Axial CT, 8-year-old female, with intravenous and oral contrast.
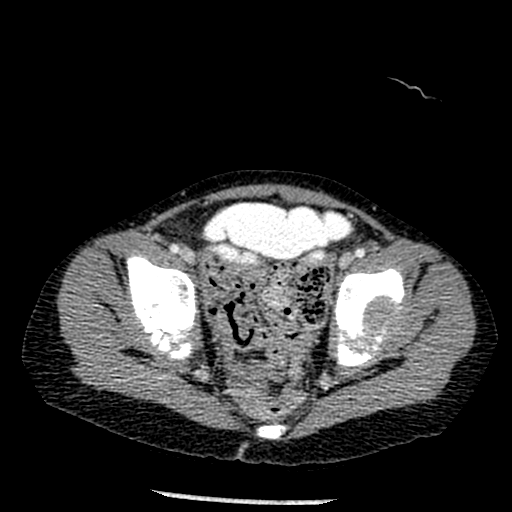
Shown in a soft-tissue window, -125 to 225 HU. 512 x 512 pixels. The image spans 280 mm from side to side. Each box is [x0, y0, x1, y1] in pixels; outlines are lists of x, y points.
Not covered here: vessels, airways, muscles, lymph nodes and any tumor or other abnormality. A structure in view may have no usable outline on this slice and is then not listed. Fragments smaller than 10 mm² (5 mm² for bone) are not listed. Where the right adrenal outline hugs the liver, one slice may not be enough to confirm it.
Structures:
[{"structure": "large bowel", "location": ["outline 206,254 221,256 261,274 290,273 320,257 328,257 333,268 329,314 314,348 305,357 254,353 226,363 212,340 200,302 197,267"]},
{"structure": "small bowel", "location": ["outline 244,200 283,208 309,206 319,213 336,214 351,229 336,237 323,253 305,262 279,268 259,265 227,255 204,238 206,226 217,212 232,202"]},
{"structure": "rectum", "location": ["outline 257,359 276,359 286,362 299,373 303,380 305,391 302,399 291,412 278,419 261,420 245,414 235,403 230,390 230,377 233,372 241,365"]},
{"structure": "bone", "location": ["outline 133,257 144,258 158,267 178,270 186,276 193,287 195,308 193,323 181,329 178,334 182,337 173,341 174,336 171,333 166,331 162,333 159,339 162,340 167,336 169,340 169,349 166,351 159,349 157,343 154,345 152,343 153,333 144,330 145,327 136,315 128,269 128,260", "[170, 343, 190, 358]", "[258, 425, 284, 437]", "outline 390,268 395,270 401,277 402,297 397,301 388,294 375,295 366,303 362,312 362,335 356,334 355,337 351,338 347,330 341,329 336,322 335,310 342,282 351,274 379,273", "outline 340,344 347,346 353,353 358,353 360,355 366,353 371,357 360,364 344,365 339,362 337,354 338,346"]},
{"structure": "body surface (skin)", "location": ["outline 249,169 306,172 340,182 427,235 477,281 493,315 495,342 474,388 439,432 357,459 283,467 193,457 154,448 69,415 43,397 26,367 22,346 38,295 60,261 93,234 190,184 217,174"]}]